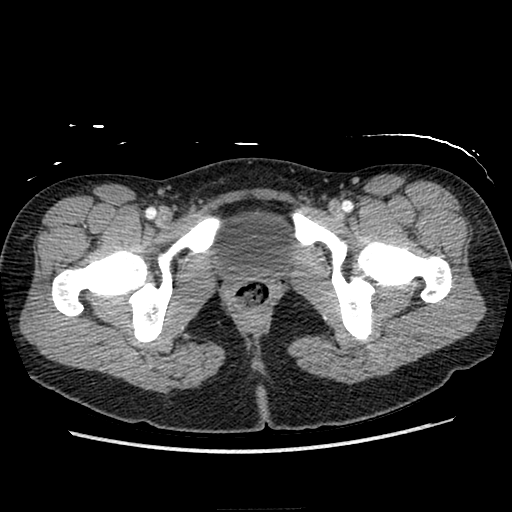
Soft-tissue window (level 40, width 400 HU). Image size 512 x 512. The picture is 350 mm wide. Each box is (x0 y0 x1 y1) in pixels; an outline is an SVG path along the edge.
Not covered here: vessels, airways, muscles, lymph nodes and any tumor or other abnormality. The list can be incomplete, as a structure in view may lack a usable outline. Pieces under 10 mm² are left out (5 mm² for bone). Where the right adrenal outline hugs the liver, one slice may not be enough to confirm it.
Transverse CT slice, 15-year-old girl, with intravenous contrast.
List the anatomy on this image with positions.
The urinary bladder is at outline M256 213L278 216L290 226L294 240V256L289 270L281 276L258 271L234 277L222 275L213 263V246L218 230L234 217Z. Rectum at (238 308 267 331). The uterus and cervix are at (231 278 270 311). The right proximal femur is at outline M119 252L133 254L143 262L145 278L140 286L132 287L120 293H102L81 287L77 291V300L83 309L75 315L64 313L56 306L52 286L57 276L68 271H81L89 265Z. Left proximal femur at outline M374 243L401 248L422 259L436 257L444 260L449 267L450 275V284L446 294L436 301L423 299L421 293L427 285L421 275H415L401 283H385L373 277L360 265L359 257L367 246Z. The other bones are at outline M207 218H214L219 223L211 244L206 250L195 253L185 246L171 257L168 268L172 292L164 315L162 329L156 338L148 342L138 340L134 335L130 297L144 283H150L156 289L160 287L163 278L158 259L194 226Z; outline M296 213H300L323 226L345 244V257L339 271L347 283L355 277L362 276V279L374 289L370 300L371 331L365 339L356 338L343 324L339 302L331 282L333 273L331 250L319 240L309 245L301 243L295 235L293 215Z. Skin surface at outline M244 157L284 160L329 172H351L382 164H423L446 170L466 182L487 205L511 257L510 296L488 356L455 374L431 395L398 411L348 427H320L306 431L262 430L240 435L163 431L106 417L40 386L30 375L20 354L1 295V243L25 204L44 188L75 176L125 174L162 179L215 162Z.